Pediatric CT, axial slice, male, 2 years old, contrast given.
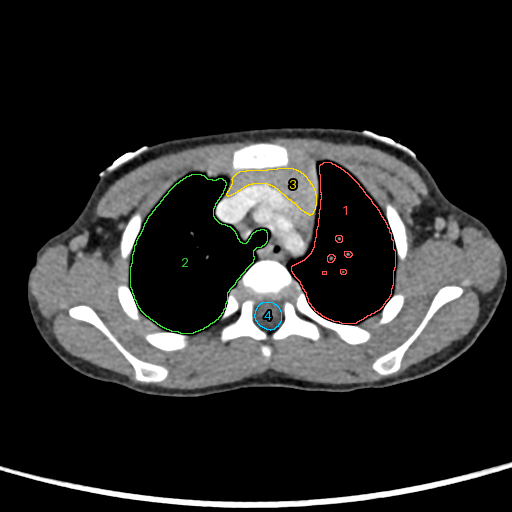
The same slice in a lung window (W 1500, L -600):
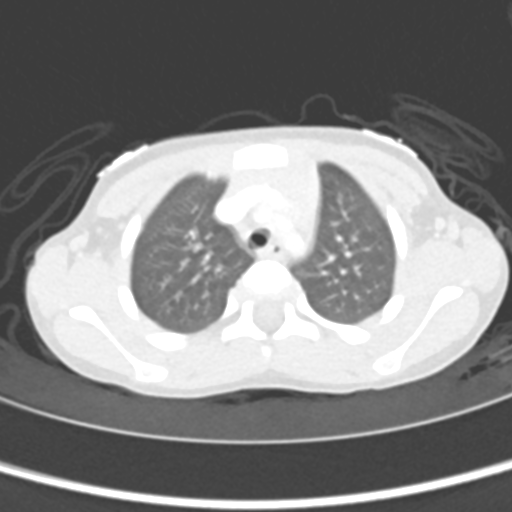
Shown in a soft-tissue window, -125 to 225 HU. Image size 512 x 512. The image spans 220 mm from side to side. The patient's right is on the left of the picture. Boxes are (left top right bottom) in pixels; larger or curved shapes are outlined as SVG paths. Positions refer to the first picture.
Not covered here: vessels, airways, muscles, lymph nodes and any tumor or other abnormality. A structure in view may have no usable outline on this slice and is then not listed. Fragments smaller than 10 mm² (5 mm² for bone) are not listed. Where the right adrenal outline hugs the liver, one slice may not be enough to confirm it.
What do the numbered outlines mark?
1: left lung
2: right lung
3: thymus
4: spinal canal
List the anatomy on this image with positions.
- Right lung: outline M191 174L225 180L223 193L213 209L214 217L230 226L243 243L260 229L266 230L267 241L253 251V262L227 293L225 308L218 319L193 333H180L160 326L140 310L130 287V266L134 245L148 216L176 183Z
- Thymus: outline M277 168H293L307 177L316 194V205L312 214L309 215L301 210L276 188L266 183L249 184L231 195H226L232 183L231 179L237 172Z
- Spinal canal: (254 302 281 330)
- Esophagus: (268 241 285 261)
- Left lung: outline M323 162L340 167L359 184L379 210L393 240L395 267L391 294L379 310L356 323L333 321L315 311L291 271V266L303 260L314 246L321 198L319 165Z
- Skeleton: outline M78 306H86L90 308L112 337L124 350L142 362L163 368L167 372L165 377L158 381L139 380L136 377V371L133 365L105 333L92 323L77 319L70 315L69 311L72 308Z; (118 286 137 319); (121 216 140 257); (147 333 184 350); outline M247 301H250L252 303V322L265 335V337L261 339H256L249 335H241L234 338L223 339V331L237 322L242 314V306Z; (225 296 237 315); (233 144 287 168); (243 260 290 292); outline M287 303L293 307L294 313L299 319L315 326L318 333V337L316 339L298 334H290L278 339L274 337L275 333L285 321V305Z; outline M301 294L304 296L308 306L324 320L335 324L358 327L368 333V338L363 342L354 344L347 342L334 329L321 324L298 308L297 299Z; outline M447 286L458 287L462 290V292L457 297L442 304L432 314L420 332L404 351L399 363V367L395 371L388 373H380L377 371L373 365L380 358L400 347L414 334L426 317L432 302L438 292L442 288Z; (381 295 403 323); (387 206 406 257)
- Outer skin contour: outline M288 127L362 130L398 142L417 157L450 200L491 233L509 263L510 280L490 320L462 354L432 373L386 387L341 392L254 387L178 397L143 393L90 377L68 365L51 349L30 310L27 291L30 272L43 246L79 214L99 178L113 162L139 148L173 139Z